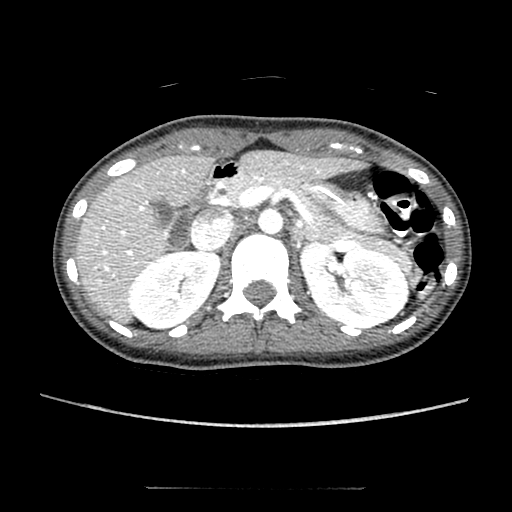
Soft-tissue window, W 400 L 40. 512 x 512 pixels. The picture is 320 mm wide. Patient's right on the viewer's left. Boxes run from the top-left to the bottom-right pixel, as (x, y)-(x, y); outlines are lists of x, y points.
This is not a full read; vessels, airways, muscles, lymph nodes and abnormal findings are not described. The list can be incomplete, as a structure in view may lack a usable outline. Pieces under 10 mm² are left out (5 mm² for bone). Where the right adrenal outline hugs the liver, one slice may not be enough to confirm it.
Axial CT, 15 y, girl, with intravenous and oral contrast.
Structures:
Liver: outline (176, 155) (211, 156) (215, 162) (187, 203) (172, 206) (162, 199) (153, 202) (164, 233) (165, 249) (128, 281) (125, 300) (132, 318) (123, 324) (99, 309) (82, 283) (76, 262) (80, 227) (96, 196) (111, 181) (157, 158); outline (251, 150) (282, 151) (312, 159) (352, 158) (368, 162) (370, 165) (364, 169) (346, 171) (329, 177) (315, 178) (294, 186) (282, 187) (264, 183) (250, 175) (242, 167) (240, 157)
Right kidney: outline (179, 251) (216, 254) (219, 258) (217, 275) (205, 299) (189, 317) (170, 327) (151, 327) (130, 308) (128, 291) (135, 277) (145, 267) (162, 255)
Gallbladder: outline (159, 200) (170, 206) (174, 212) (171, 222) (167, 229) (165, 229) (154, 205) (155, 202)
Duodenum: outline (193, 202) (199, 203) (200, 206) (193, 213) (191, 219) (189, 239) (182, 249) (174, 249) (168, 242) (168, 234) (170, 229) (178, 213)
Stomach: outline (226, 160) (236, 161) (241, 169) (242, 176) (234, 181) (215, 181) (206, 194) (203, 202) (197, 200) (196, 197) (198, 193) (215, 165); outline (317, 181) (327, 182) (339, 188) (355, 191) (364, 195) (376, 210) (385, 232) (380, 234) (344, 225) (332, 209) (314, 202) (301, 190) (303, 185)
Pancreas: outline (245, 174) (259, 183) (247, 186) (240, 193) (238, 199) (241, 206) (240, 208) (231, 207) (229, 205) (229, 200) (225, 195) (214, 195) (216, 190) (220, 188) (223, 183) (237, 182) (241, 180); outline (294, 188) (297, 188) (309, 201) (349, 232) (384, 240) (397, 246) (409, 258) (411, 263) (410, 272) (406, 272) (389, 255) (377, 249) (360, 245) (349, 239) (325, 242) (305, 237) (305, 230) (313, 225) (316, 220) (295, 193) (293, 190)
Spinal canal: (245, 279)-(276, 305)
Left kidney: outline (312, 243) (323, 244) (331, 250) (326, 267) (343, 293) (350, 289) (343, 261) (351, 249) (372, 250) (386, 256) (405, 277) (408, 290) (406, 301) (391, 318) (372, 327) (360, 328) (331, 318) (314, 302) (306, 283) (301, 257) (305, 247)
Large intestine: outline (373, 169) (392, 169) (407, 175) (441, 210) (439, 237) (445, 253) (444, 277) (441, 285) (422, 300) (415, 296) (410, 285) (415, 263) (409, 248) (417, 240) (402, 238) (390, 229) (370, 184) (369, 173)
Bones: (66, 259)-(77, 281); (73, 200)-(86, 217); (108, 160)-(134, 175); (110, 322)-(131, 336); (170, 325)-(186, 337); outline (251, 236) (269, 236) (287, 253) (287, 290) (298, 308) (292, 322) (281, 317) (273, 309) (265, 311) (259, 319) (250, 312) (237, 313) (223, 319) (224, 314) (219, 306) (232, 292) (232, 255) (236, 247) with a hole (255, 279) (264, 279) (276, 289) (274, 298) (262, 309) (250, 303) (242, 293) (242, 290); (342, 325)-(359, 335); (393, 317)-(415, 333); (408, 169)-(428, 183); (444, 208)-(454, 224); (445, 263)-(456, 284)
Skin surface: outline (203, 114) (344, 120) (380, 132) (429, 162) (459, 199) (471, 240) (467, 284) (443, 323) (421, 344) (398, 357) (370, 365) (336, 369) (295, 365) (202, 371) (177, 369) (128, 361) (93, 339) (67, 308) (54, 275) (52, 249) (62, 207) (86, 172) (124, 142) (160, 124)